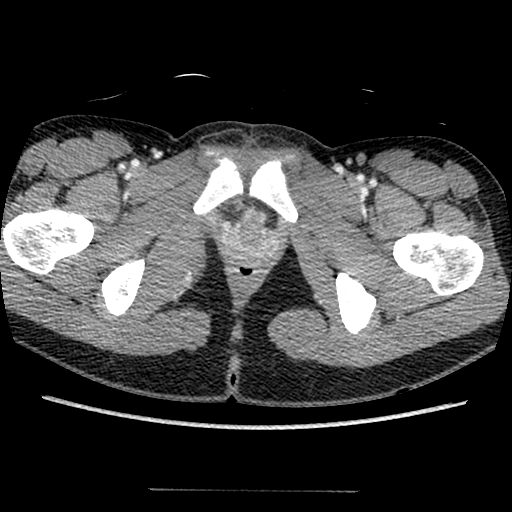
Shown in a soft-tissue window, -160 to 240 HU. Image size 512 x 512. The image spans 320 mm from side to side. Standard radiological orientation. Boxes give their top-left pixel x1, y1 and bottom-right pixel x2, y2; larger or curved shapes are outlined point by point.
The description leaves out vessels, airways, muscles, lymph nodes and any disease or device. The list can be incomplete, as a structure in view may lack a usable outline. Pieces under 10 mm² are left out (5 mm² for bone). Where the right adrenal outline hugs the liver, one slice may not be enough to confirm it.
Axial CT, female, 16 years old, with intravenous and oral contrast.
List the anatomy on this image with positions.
| Structure | Location |
|---|---|
| Rectum | outline [249, 259, 256, 259, 260, 261, 263, 266, 263, 272, 252, 288, 242, 295, 239, 294, 234, 287, 233, 269, 237, 263] |
| Right proximal femur | outline [51, 210, 76, 214, 88, 220, 92, 225, 93, 234, 84, 248, 59, 258, 46, 273, 39, 273, 23, 267, 11, 258, 6, 247, 4, 229, 21, 214] |
| Left proximal femur | outline [411, 234, 463, 236, 472, 240, 479, 247, 482, 256, 481, 267, 475, 280, 460, 291, 441, 294, 426, 278, 403, 269, 396, 262, 393, 249, 398, 240] |
| Other bones | outline [140, 259, 144, 261, 144, 269, 134, 299, 123, 313, 115, 315, 111, 313, 105, 305, 105, 300, 101, 289, 102, 283, 116, 268, 127, 262]; outline [224, 158, 228, 159, 235, 165, 235, 169, 241, 180, 242, 191, 221, 201, 204, 214, 197, 214, 193, 209, 194, 204, 199, 199, 208, 184, 211, 173, 220, 165, 219, 161]; outline [270, 161, 279, 161, 280, 163, 280, 169, 284, 176, 286, 190, 297, 212, 297, 218, 294, 222, 288, 221, 269, 204, 250, 194, 250, 186, 253, 176, 262, 165]; outline [342, 272, 349, 273, 348, 276, 360, 283, 365, 291, 375, 299, 375, 306, 368, 322, 356, 333, 352, 333, 346, 328, 341, 320, 339, 312, 340, 310, 337, 300, 335, 281, 338, 274] |
| Outer skin contour | outline [70, 114, 122, 118, 172, 134, 209, 122, 230, 120, 280, 124, 330, 145, 389, 136, 432, 136, 461, 146, 496, 179, 510, 214, 510, 298, 495, 343, 483, 356, 425, 385, 380, 399, 327, 407, 267, 407, 236, 401, 197, 403, 147, 397, 104, 385, 29, 350, 15, 338, 1, 298, 1, 213, 19, 159, 34, 130, 47, 120] |